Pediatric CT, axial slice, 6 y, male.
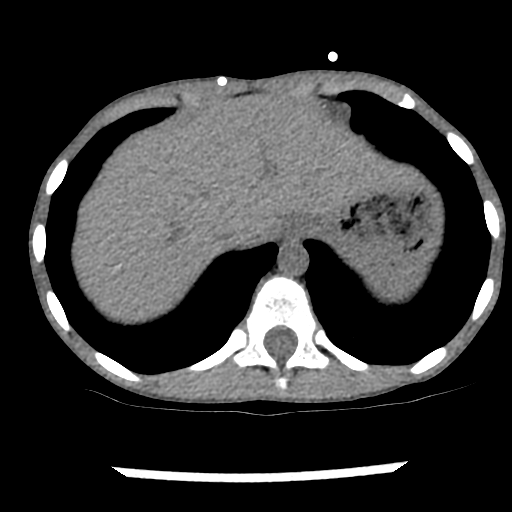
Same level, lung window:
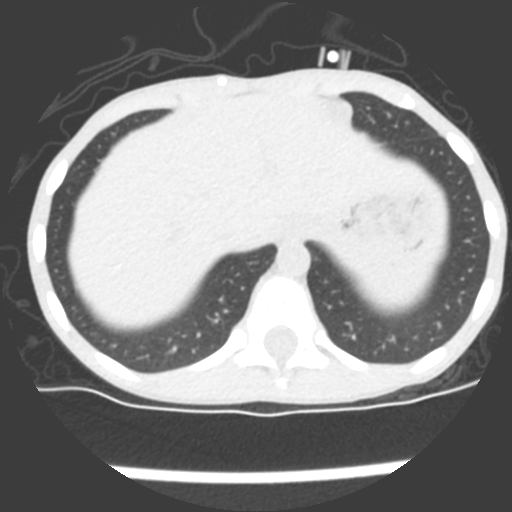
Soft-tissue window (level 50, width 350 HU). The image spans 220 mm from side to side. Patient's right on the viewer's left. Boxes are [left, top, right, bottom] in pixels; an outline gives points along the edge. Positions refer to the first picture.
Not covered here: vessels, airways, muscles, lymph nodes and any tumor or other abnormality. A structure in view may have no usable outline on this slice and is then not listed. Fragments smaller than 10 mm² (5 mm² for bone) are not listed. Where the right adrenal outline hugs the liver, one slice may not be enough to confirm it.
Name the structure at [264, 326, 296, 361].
Vertebral canal.
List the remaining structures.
- Right lung: outline 151,108 165,108 172,112 124,137 101,162 77,202 69,242 69,263 75,285 93,311 108,324 120,328 151,324 175,312 188,299 204,273 223,254 243,252 271,242 277,252 273,264 255,284 245,314 216,351 184,367 158,373 139,373 93,347 72,326 54,292 44,257 50,202 71,162 103,128 133,112
- Left lung: outline 353,90 370,92 400,108 412,110 447,141 467,165 475,181 489,233 485,278 465,322 440,347 410,363 369,363 335,345 314,310 306,284 310,254 305,242 314,240 331,251 372,302 382,308 398,308 413,302 422,293 444,251 446,202 440,188 415,163 390,156 364,133 353,129 352,107 340,97 342,93
- Esophagus: [284, 218, 302, 234]
- Liver: outline 258,95 291,96 318,106 372,153 416,168 423,176 423,184 367,191 328,212 291,211 271,228 234,249 218,254 185,296 163,315 139,324 118,323 106,318 90,303 78,284 71,244 78,208 110,156 129,136 177,114 211,102
- Spleen: [363, 263, 429, 303]
- Stomach: outline 427,183 437,192 444,217 439,248 431,260 403,262 363,273 349,264 328,241 304,235 303,214 328,214 366,194 393,188 417,190
- Bone: [33, 225, 45, 261]; [46, 160, 67, 193]; [47, 292, 68, 330]; [95, 353, 138, 380]; outline 278,277 295,282 303,290 315,324 311,341 328,359 326,365 312,368 302,365 287,367 287,361 296,350 298,337 290,327 282,323 271,327 262,341 265,350 275,362 274,367 263,364 239,365 234,356 243,351 246,348 244,346 209,368 191,369 193,365 218,351 237,329 246,335 245,345 248,345 247,320 256,298 268,281; [279, 378, 285, 387]; outline 320,330 335,347 364,363 367,367 363,370 352,369 343,363 334,353 322,344 317,343 315,340 315,336; [399, 94, 414, 107]; [411, 348, 445, 373]; [448, 134, 472, 163]; [473, 279, 493, 319]; [484, 201, 499, 237]
- Body surface (skin): outline 326,66 377,76 402,86 471,149 507,226 499,259 497,291 485,318 459,352 434,375 357,401 313,405 297,402 172,403 145,397 101,375 58,332 46,312 36,279 32,228 44,184 54,165 103,110 139,90 188,78 258,79